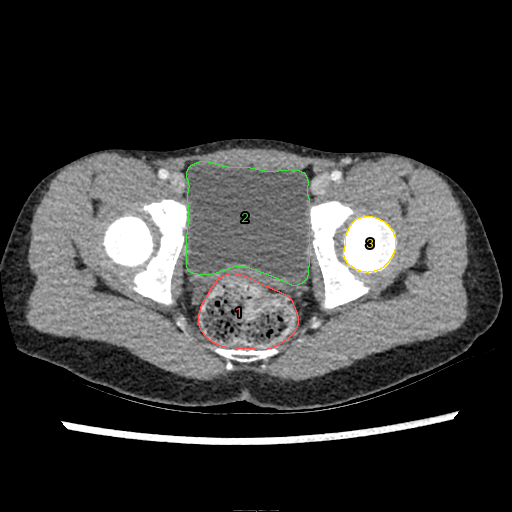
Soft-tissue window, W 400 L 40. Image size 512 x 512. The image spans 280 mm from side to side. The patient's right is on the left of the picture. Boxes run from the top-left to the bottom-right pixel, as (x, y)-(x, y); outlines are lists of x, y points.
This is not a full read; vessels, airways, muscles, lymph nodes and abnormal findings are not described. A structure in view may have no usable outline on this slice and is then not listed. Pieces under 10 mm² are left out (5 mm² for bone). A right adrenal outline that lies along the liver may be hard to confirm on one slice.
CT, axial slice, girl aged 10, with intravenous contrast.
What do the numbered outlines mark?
1: rectum
2: urinary bladder
3: left femoral head
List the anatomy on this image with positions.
Right femoral head at (104, 216)-(152, 265); 5.9 cm². The urinary bladder is at outline (199, 161) (228, 167) (265, 171) (291, 169) (305, 173) (309, 198) (309, 266) (307, 278) (302, 283) (291, 285) (243, 266) (212, 274) (188, 271) (185, 254) (189, 186) (186, 171); 39.5 cm². Rectum: outline (229, 273) (247, 276) (287, 295) (298, 316) (295, 331) (283, 342) (267, 349) (225, 347) (209, 340) (198, 324) (200, 306) (216, 280); 17.6 cm². The left femoral head is at (343, 216)-(395, 272); 7.1 cm². The other bones are at outline (170, 199) (185, 206) (186, 221) (182, 228) (182, 247) (171, 275) (171, 302) (163, 303) (136, 291) (134, 288) (137, 286) (134, 278) (144, 271) (152, 258) (157, 255) (163, 235) (150, 213) (143, 208) (145, 205); outline (219, 348) (226, 350) (244, 350) (247, 352) (250, 350) (257, 351) (268, 349) (275, 349) (277, 351) (264, 358) (261, 358) (254, 354) (233, 353) (231, 355) (231, 358) (226, 357) (217, 352) (216, 350); outline (331, 201) (347, 206) (352, 211) (335, 229) (332, 236) (336, 258) (368, 290) (355, 299) (330, 308) (325, 306) (325, 285) (313, 246) (315, 238) (311, 226) (310, 210) (313, 206). Skin surface at outline (241, 138) (278, 140) (330, 152) (398, 154) (448, 176) (473, 204) (495, 258) (501, 282) (501, 302) (491, 325) (464, 353) (431, 371) (338, 407) (299, 413) (241, 403) (181, 407) (145, 401) (82, 379) (36, 359) (20, 348) (1, 298) (1, 250) (27, 198) (46, 176) (82, 156) (102, 150) (176, 150).